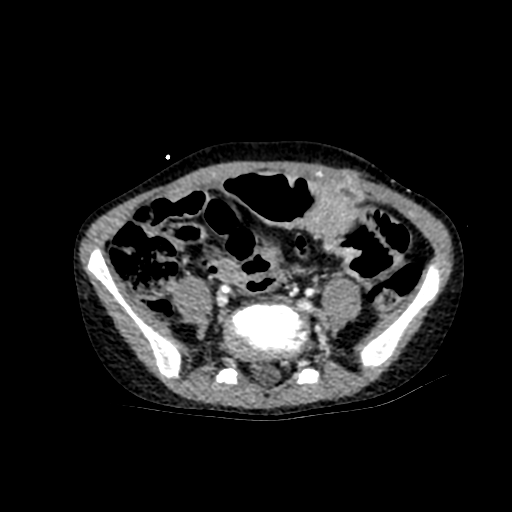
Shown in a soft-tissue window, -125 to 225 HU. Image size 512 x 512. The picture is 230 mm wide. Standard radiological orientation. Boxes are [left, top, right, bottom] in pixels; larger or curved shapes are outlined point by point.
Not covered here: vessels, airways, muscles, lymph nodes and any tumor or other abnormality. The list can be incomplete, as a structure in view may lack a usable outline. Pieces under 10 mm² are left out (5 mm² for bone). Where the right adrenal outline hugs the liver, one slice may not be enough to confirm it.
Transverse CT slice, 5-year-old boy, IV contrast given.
Structures:
[{"structure": "large intestine", "location": ["outline 142,205 148,205 151,209 147,227 153,232 167,226 168,236 177,249 177,272 168,290 173,309 173,315 169,319 161,318 141,305 118,279 108,258 108,244 113,234", "[203, 196, 240, 237]", "[205, 234, 224, 253]", "[293, 233, 309, 257]", "outline 408,262 420,264 422,267 421,277 413,290 405,299 388,311 380,313 372,309 366,299 368,291 398,267"]},
{"structure": "small intestine", "location": ["[148, 189, 207, 244]", "outline 239,227 253,230 261,246 278,247 283,256 281,264 283,268 294,265 301,268 319,265 309,274 291,275 274,291 255,295 246,294 236,286 217,279 198,261 205,254 202,247 204,245 219,255 225,254 226,239", "outline 247,171 278,171 303,176 333,189 352,205 376,206 411,230 411,247 384,276 372,283 361,284 343,270 343,260 339,255 324,249 319,235 301,227 270,225 220,189 222,179"]},
{"structure": "skeleton", "location": ["outline 96,249 99,250 117,291 130,309 147,326 167,340 177,350 179,354 179,367 176,376 168,377 159,370 154,351 147,337 113,294 89,270 88,263 90,256", "[216, 368, 237, 383]", "outline 254,305 283,305 290,308 298,315 297,318 301,322 295,332 297,334 304,332 304,339 297,335 293,337 292,339 295,342 298,341 300,343 296,348 291,349 274,349 271,347 262,349 255,347 246,336 236,332 232,321 233,316 239,311", "[297, 369, 318, 383]", "outline 431,266 437,270 439,278 436,293 408,322 391,354 378,365 365,365 361,355 363,349 385,331 408,308 418,294"]},
{"structure": "outer skin contour", "location": ["outline 276,140 322,142 355,152 431,201 449,218 463,250 463,282 455,315 443,341 427,365 411,380 384,395 356,403 283,415 246,415 169,407 137,397 121,386 105,368 84,325 74,278 74,247 82,225 102,205 193,152 226,142"]}]